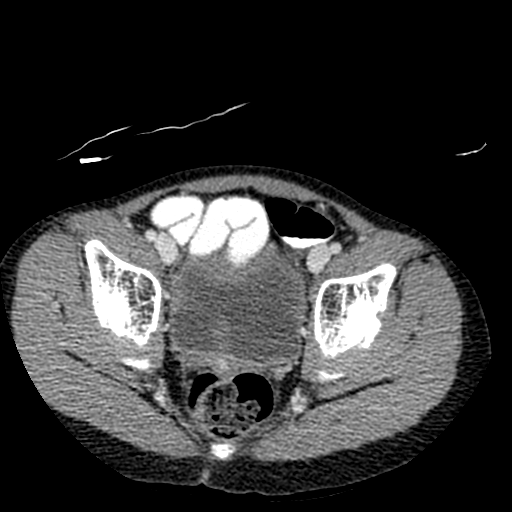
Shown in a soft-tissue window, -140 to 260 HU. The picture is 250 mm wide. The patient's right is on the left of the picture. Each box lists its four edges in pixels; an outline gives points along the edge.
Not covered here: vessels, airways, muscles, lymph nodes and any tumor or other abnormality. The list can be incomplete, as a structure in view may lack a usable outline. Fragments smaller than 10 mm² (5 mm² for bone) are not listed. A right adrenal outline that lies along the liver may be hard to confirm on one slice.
Transverse CT slice, 7 y, girl, with intravenous and oral contrast.
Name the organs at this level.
Small intestine, large intestine, urinary bladder and rectum.
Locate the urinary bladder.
Outline (207, 263) (280, 263) (294, 272) (302, 289) (302, 326) (297, 355) (289, 365) (276, 369) (230, 367) (193, 361) (181, 354) (174, 339) (172, 321) (176, 283) (188, 268); 30.1 cm².
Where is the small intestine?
Outline (238, 189) (249, 190) (257, 196) (267, 220) (269, 245) (258, 257) (236, 259) (219, 255) (197, 259) (157, 226) (150, 213) (152, 204) (161, 196) (211, 194); 15.8 cm².
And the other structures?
- Large intestine: left=265, top=198, right=334, bottom=249; 5.6 cm²
- Rectum: outline (230, 369) (255, 370) (266, 375) (276, 393) (276, 408) (270, 422) (257, 435) (241, 441) (219, 442) (208, 436) (192, 419) (186, 402) (187, 389) (191, 380) (203, 371); 13.0 cm²
- Bones: outline (94, 239) (121, 260) (147, 270) (161, 289) (156, 328) (149, 333) (148, 339) (141, 346) (131, 338) (118, 336) (110, 328) (102, 327) (95, 314) (85, 250) (85, 245); left=123, top=358, right=149, bottom=368; left=212, top=442, right=235, bottom=458; outline (383, 263) (393, 266) (395, 275) (387, 292) (386, 307) (376, 313) (381, 325) (370, 346) (365, 348) (356, 344) (333, 357) (324, 356) (314, 332) (314, 311) (320, 288) (330, 279) (365, 273); left=320, top=371, right=342, bottom=379
- Skin surface: outline (225, 164) (277, 167) (321, 180) (425, 235) (458, 266) (473, 286) (489, 333) (489, 355) (483, 371) (446, 426) (419, 452) (394, 469) (342, 487) (282, 496) (227, 493) (203, 487) (139, 481) (120, 472) (86, 447) (52, 410) (30, 376) (1, 300) (1, 254) (25, 230) (54, 212) (118, 194) (174, 172)